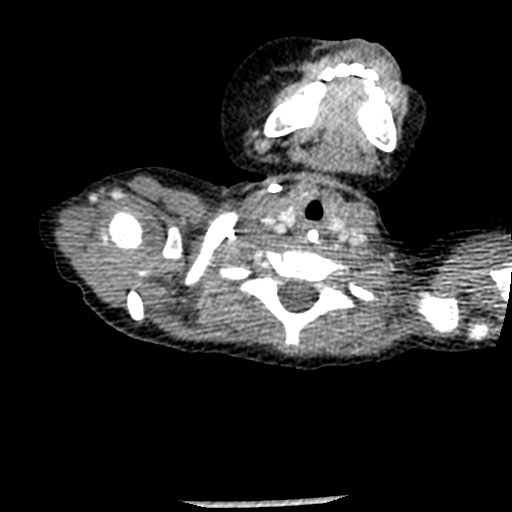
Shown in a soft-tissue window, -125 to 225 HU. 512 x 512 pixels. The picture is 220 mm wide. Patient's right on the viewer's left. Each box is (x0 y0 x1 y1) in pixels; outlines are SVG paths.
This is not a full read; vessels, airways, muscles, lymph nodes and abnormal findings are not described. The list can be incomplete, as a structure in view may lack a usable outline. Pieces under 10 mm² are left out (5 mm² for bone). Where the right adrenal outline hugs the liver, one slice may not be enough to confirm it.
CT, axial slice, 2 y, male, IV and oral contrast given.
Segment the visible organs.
Spinal canal: (276 279 318 314)
Esophagus: (301 225 322 248)
Bones: (109 212 141 248); (127 291 143 319); (163 227 181 258); outline M232 212L236 215L237 218L231 230L213 250L211 257L208 260L209 262L197 280L189 284L186 283L188 273L201 252L204 238L211 223L221 215Z; (221 267 249 279); outline M266 277L278 282L276 284V295L282 307L290 313L299 314L309 310L320 298L321 290L324 287L339 291L351 301L352 306L331 309L318 315L299 330L296 344H288L286 343V329L284 324L258 297L241 289L242 285L248 281Z; outline M314 81H319L324 84L326 92L319 102L318 105L320 109L313 123L307 127L297 128L283 135L274 137L266 135L264 132L265 125L272 112L299 89Z; (267 251 344 281); outline M340 63L346 65L359 63L365 69H373L378 75L374 83L386 94L392 96L391 101L387 98L385 100V103L389 106L395 128V145L392 150L385 151L370 142L358 122L357 111L362 103L368 99L362 82L364 79L361 76L351 74L340 77L334 76L329 81L321 77L318 78L320 73L327 67L334 68Z; (350 283 373 300); (420 294 458 331); (471 325 487 337); (490 268 510 300)
Skin surface: outline M285 36L360 39L377 44L394 58L421 96L425 107L421 134L404 169L379 201L383 219L396 235L408 243L420 245L485 221L510 223V306L496 337L487 346L465 352L413 351L376 363L319 369H295L223 355L181 351L133 338L109 325L91 309L57 268L40 234L41 219L53 205L90 184L106 176L141 167L170 168L215 181L227 180L233 175L220 129L226 86L248 54L270 40Z